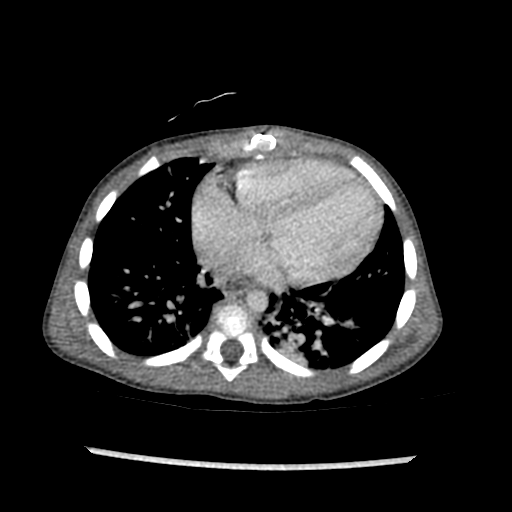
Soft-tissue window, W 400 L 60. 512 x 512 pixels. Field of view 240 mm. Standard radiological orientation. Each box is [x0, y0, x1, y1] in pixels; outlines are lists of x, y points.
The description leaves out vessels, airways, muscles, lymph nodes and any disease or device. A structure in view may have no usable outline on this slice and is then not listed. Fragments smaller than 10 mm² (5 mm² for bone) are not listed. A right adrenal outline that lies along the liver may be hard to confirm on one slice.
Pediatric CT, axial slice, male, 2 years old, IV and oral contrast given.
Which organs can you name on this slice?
Right lung, heart, spinal canal, esophagus and left lung.
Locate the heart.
Outline 296,156 317,156 337,162 361,176 376,193 382,207 382,223 373,245 361,262 335,278 285,290 263,287 241,275 221,275 201,262 194,251 191,213 194,191 199,182 211,170 228,162.
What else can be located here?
- Right lung: outline 181,158 193,158 199,166 209,165 191,192 189,239 198,268 193,284 207,294 216,291 220,296 210,303 205,323 197,332 192,331 192,322 188,319 181,328 178,326 178,318 184,314 182,306 186,295 176,293 167,298 165,310 160,312 156,323 160,327 163,324 172,326 179,339 171,341 163,349 153,347 135,353 113,341 92,306 89,278 94,242 106,215 136,181 162,167 172,178 171,164 with a hole 171,189 176,190 172,205 162,212 157,205 166,199 with a hole 125,283 140,290 141,299 147,301 158,294 160,297 154,306 128,310 126,299 115,304 108,294 with a hole 134,313 144,318 139,324 126,320 with a hole 149,325 154,329 154,346 140,342
- Spinal canal: [220, 338, 243, 359]
- Esophagus: [222, 278, 248, 296]
- Left lung: [305, 285, 325, 294]; outline 387,212 393,217 397,228 403,260 403,290 393,320 374,343 357,354 338,357 330,352 332,347 324,343 325,331 337,327 349,332 360,330 362,318 355,318 353,314 343,317 331,311 327,307 328,297 334,292 346,292 342,287 346,284 343,281 374,251
- Bones: [74, 282, 89, 314]; [79, 239, 92, 267]; [89, 324, 113, 355]; [96, 192, 115, 219]; [140, 157, 158, 173]; outline 198,336 201,338 200,344 182,361 177,361 174,363 159,366 151,365 148,363 150,359 176,350 186,345; outline 232,312 234,312 235,315 240,313 244,318 242,320 245,325 241,332 243,334 251,334 255,344 256,360 247,363 245,368 231,380 228,380 213,361 205,358 204,353 207,350 207,344 210,336 214,332 220,332 225,336 225,339 219,347 219,352 222,357 219,365 228,369 237,368 242,365 240,363 240,358 244,353 244,347 242,343 238,339 237,335 232,336 228,331 226,331 223,327 224,323 219,320 221,316 225,316 223,313 230,316; [244, 134, 276, 150]; outline 263,338 266,339 268,344 274,350 305,368 309,372 309,374 305,376 298,376 278,367 263,352 261,345; outline 356,156 365,162 376,173 388,189 394,201 393,208 381,198 366,177 352,165 351,161; outline 383,341 386,341 388,343 381,355 362,370 353,373 351,370 353,368 354,362 376,344; [397, 290, 415, 327]; [404, 240, 416, 277]
- Skin surface: outline 259,124 289,126 344,140 374,157 393,177 415,219 441,312 439,334 425,355 398,375 346,397 297,405 253,405 210,397 141,391 74,365 56,354 43,332 46,303 74,226 88,197 104,176 137,150 159,140 203,130